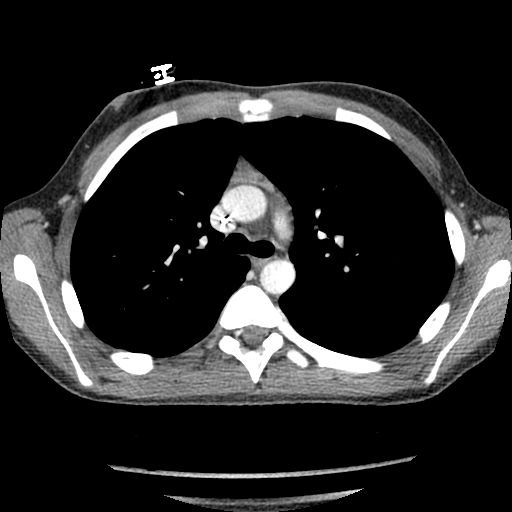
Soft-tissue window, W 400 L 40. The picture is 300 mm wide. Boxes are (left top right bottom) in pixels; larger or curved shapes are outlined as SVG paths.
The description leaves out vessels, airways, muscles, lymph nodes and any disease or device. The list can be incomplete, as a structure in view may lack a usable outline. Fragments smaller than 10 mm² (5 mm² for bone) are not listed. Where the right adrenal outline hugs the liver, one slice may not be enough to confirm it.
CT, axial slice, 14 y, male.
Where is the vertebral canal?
At (238 325 264 348).
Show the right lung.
Outline M219 118L238 123L235 130L237 157L209 212V225L221 235L219 245L226 254L249 261L245 277L227 298L211 329L182 351L172 355H153L116 347L101 339L87 323L72 280V240L80 215L114 167L141 140L165 128Z with a hole M204 234L208 237V244L203 250H196L197 239Z with a hole M175 243L180 245V249L167 268L163 261Z.
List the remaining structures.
Left lung: outline M304 116L352 124L389 141L422 176L441 207L453 257L451 279L440 301L415 334L386 353L361 357L325 347L298 332L280 306V299L296 281V266L290 258V249L296 242L294 209L284 192L246 158V126Z with a hole M317 207L322 209L318 223L328 234L329 241L319 240L311 228L315 223L313 211Z with a hole M333 233L345 235L343 250L332 244Z
Esophagus: (254 259 268 270)
Bone: outline M18 254L27 256L34 264L41 291L47 304V308L51 318L58 331L68 343L81 370L91 381L89 385H84L79 380L73 362L65 346L52 329L42 302L35 290L27 283L16 279L14 275L13 262L14 258Z; outline M64 282H66L73 288L80 307L83 320L81 326L79 327L70 319L65 308L61 289L62 284Z; outline M170 112H175L177 122L175 124L156 129L135 142L118 159L87 199L85 197V194L89 185L99 169L116 148L138 128Z; (112 352 152 374); outline M274 332L282 337V344L269 357L256 382L251 378L249 371L243 363L234 355L225 352L220 347L219 343L221 339L227 335L238 341L240 351L243 354L253 351L258 355H261L265 349L262 345L264 340Z; outline M245 286L258 287L283 315L282 320L302 338L332 352L373 362L379 366L378 369L356 373L333 367H321L312 355L288 338L276 325L265 327L251 323L227 329L220 323L224 310L233 295Z; (240 99 271 120); (288 351 306 366); outline M338 108L365 116L380 126L389 136L385 137L357 123L337 119L336 111Z; outline M444 304H447L449 307L444 322L437 333L431 339L428 341H424L420 332L422 326L433 312L438 307Z; outline M499 260H507L509 262L510 269L507 281L503 285L491 289L478 302L463 332L446 352L438 365L434 378L431 381L427 382L426 379L431 373L432 368L436 364L435 363L440 352L459 331L466 319V316L484 283L489 268Z; outline M448 212L455 218L459 224L464 239V256L460 262L457 260L450 244L445 219L446 214Z
Body surface (skin): outline M184 79L243 85L349 82L395 94L418 111L444 140L470 182L510 215V300L489 354L438 394L422 401L398 405H129L80 397L49 377L17 343L1 299V214L10 204L38 189L55 173L82 133L114 98L147 85L171 87Z